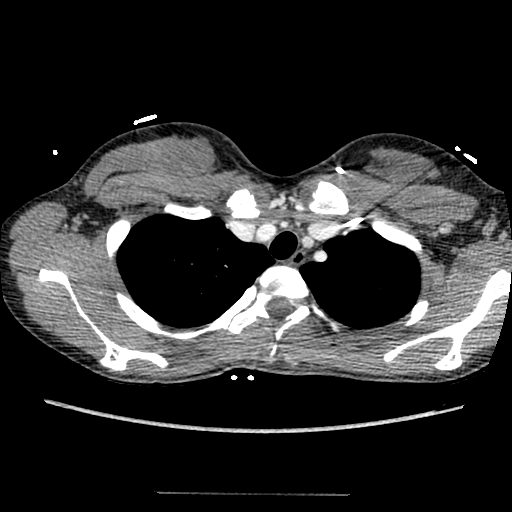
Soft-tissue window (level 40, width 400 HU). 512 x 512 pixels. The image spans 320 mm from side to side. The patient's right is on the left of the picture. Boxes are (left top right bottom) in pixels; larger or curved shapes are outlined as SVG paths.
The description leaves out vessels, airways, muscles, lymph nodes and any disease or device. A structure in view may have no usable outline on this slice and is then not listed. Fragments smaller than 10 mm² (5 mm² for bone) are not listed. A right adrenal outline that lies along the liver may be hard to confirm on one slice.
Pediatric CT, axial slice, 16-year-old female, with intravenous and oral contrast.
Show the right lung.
Outline M153 216H172L183 220L215 218L240 242L264 246L271 263L214 319L186 327L165 323L138 303L118 266V252L130 231Z.
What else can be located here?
- Right breast: outline M169 123L198 124L221 133L239 150V164L229 171L205 176L131 171L112 175L94 195L84 196L77 191L75 181L79 172L105 144L135 130Z
- Spinal canal: (267 297 291 317)
- Esophagus: (289 250 306 266)
- Left lung: outline M359 230L372 232L408 250L419 269V288L413 304L401 316L380 325L355 327L334 318L316 300L300 272L305 264L321 263L328 258L324 246L329 240L344 238Z
- Left breast: outline M382 133L409 136L444 150L464 166L468 185L454 187L397 183L350 170L339 162L337 152L343 146L359 138Z
- Skeleton: outline M41 269L57 270L66 275L71 290L80 308L93 325L110 341L131 350L156 353L161 356L167 364L161 367L148 359L132 358L126 362L125 368L121 370L113 369L104 365L100 361L106 353V345L103 340L92 326L80 315L69 291L63 284L56 281H40L39 272Z; outline M120 220H125L129 223V230L110 256L108 254L106 247L107 233L109 229Z; outline M253 286L257 295L261 292L271 295L264 304L268 315L266 318L257 315L256 319L243 327L239 333H233L226 328H219L206 330L190 338H177L144 329L122 309L117 298L119 293L128 298L151 317L159 329L172 335L196 332L209 327L247 289Z; (164 204 210 219); (227 189 259 217); (259 266 307 298); (271 345 276 354); outline M301 305L307 307L309 312L308 314L298 322L293 323L284 329L280 336L277 338L276 332L289 321L286 318Z; (312 181 347 213); (313 307 323 315); outline M375 221H382L387 225L401 230L414 237L418 241L420 249L414 250L404 244L392 241L384 237L374 229L373 223Z; outline M500 270H504L509 274V290L506 294L494 300L489 307L488 311L490 312L464 336L460 348L462 361L457 367L439 369L434 365L451 349L453 339L449 336L430 337L404 348L388 362L384 359V355L397 346L441 330L466 318L476 307L475 304L479 301L483 293L482 290L488 280Z; outline M420 301L427 302L426 311L421 318L416 322L407 325L406 324L411 317L413 308Z
- Outer skin contour: outline M151 122H190L213 128L229 138L259 168L277 175L301 171L349 142L376 133L421 138L461 158L501 194L510 214V299L493 350L484 366L465 379L447 384L388 383L333 376L241 371L181 385H130L94 375L43 343L13 315L1 297V224L28 201L68 180L104 143Z